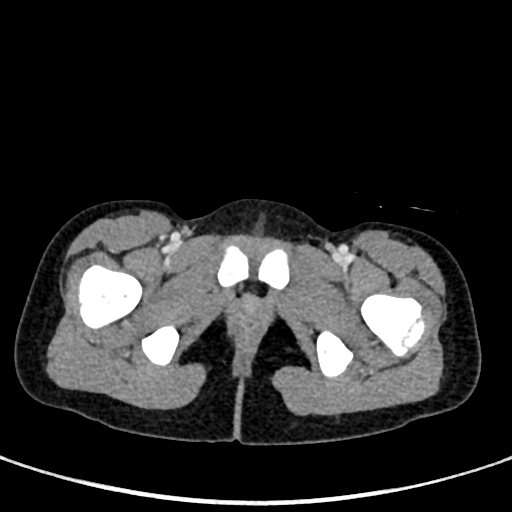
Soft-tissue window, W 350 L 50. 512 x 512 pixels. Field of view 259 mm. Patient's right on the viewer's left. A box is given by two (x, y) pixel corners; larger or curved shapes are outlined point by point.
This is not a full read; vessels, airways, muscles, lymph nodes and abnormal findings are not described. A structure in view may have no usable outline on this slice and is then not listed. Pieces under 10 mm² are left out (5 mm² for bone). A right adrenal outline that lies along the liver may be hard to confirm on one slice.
Transverse CT slice, 5-year-old female, contrast given.
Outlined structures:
Right proximal femur at outline (95, 265) (132, 276) (139, 282) (142, 292) (139, 301) (129, 313) (105, 325) (92, 328) (84, 322) (81, 316) (78, 286) (85, 271). Left proximal femur at outline (373, 294) (385, 294) (399, 298) (411, 297) (421, 306) (420, 314) (424, 322) (423, 333) (420, 339) (403, 355) (395, 355) (366, 324) (360, 313) (362, 302). Other bones at (142, 326)-(177, 365); (218, 247)-(247, 285); (259, 250)-(288, 288); (317, 332)-(351, 375). The outer skin contour is at outline (132, 199) (160, 202) (187, 216) (201, 215) (236, 200) (265, 199) (293, 206) (331, 228) (380, 221) (424, 232) (451, 253) (469, 288) (481, 351) (480, 371) (473, 391) (450, 411) (377, 437) (345, 444) (290, 448) (148, 439) (115, 431) (37, 401) (18, 378) (14, 344) (22, 309) (42, 254) (56, 232) (79, 212) (104, 202).